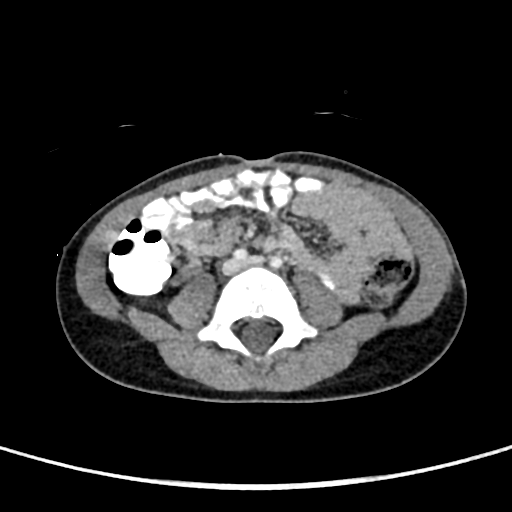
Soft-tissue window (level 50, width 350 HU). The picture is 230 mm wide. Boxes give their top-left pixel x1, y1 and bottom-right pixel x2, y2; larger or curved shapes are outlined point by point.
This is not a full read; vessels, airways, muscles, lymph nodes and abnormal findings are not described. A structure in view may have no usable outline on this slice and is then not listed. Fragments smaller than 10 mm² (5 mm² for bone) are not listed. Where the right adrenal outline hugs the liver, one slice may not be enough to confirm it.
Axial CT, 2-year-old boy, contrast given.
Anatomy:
[{"structure": "large bowel", "location": ["outline [136, 216, 141, 218, 145, 228, 158, 228, 169, 246, 168, 259, 171, 274, 162, 288, 152, 294, 130, 293, 118, 288, 113, 281, 108, 264, 108, 255, 115, 239, 128, 221]", "outline [386, 255, 402, 256, 411, 259, 414, 264, 414, 272, 390, 305, 382, 308, 370, 307, 366, 305, 361, 298, 362, 281, 370, 266, 377, 259]"]},
{"structure": "small bowel", "location": ["outline [269, 169, 278, 169, 291, 179, 308, 177, 347, 184, 372, 195, 399, 226, 411, 246, 412, 256, 398, 253, 378, 256, 361, 277, 359, 302, 346, 305, 318, 277, 298, 267, 285, 250, 263, 251, 262, 246, 271, 227, 268, 216, 260, 209, 235, 204, 212, 212, 192, 213, 195, 220, 211, 218, 214, 226, 232, 212, 239, 214, 242, 221, 233, 230, 233, 245, 228, 253, 212, 257, 204, 270, 172, 285, 170, 280, 174, 267, 169, 257, 170, 243, 160, 227, 145, 225, 141, 215, 143, 207, 155, 199, 204, 187, 245, 170]"]},
{"structure": "bone", "location": ["outline [256, 267, 275, 274, 283, 281, 295, 301, 299, 316, 316, 333, 301, 338, 292, 347, 282, 347, 269, 353, 283, 333, 284, 327, 277, 319, 264, 314, 260, 317, 240, 317, 229, 326, 248, 355, 236, 349, 222, 347, 215, 340, 200, 339, 198, 334, 212, 321, 227, 284, 235, 276]"]},
{"structure": "body surface (skin)", "location": ["outline [291, 151, 325, 154, 373, 171, 413, 195, 439, 222, 457, 257, 466, 290, 460, 327, 440, 358, 412, 380, 393, 389, 316, 403, 218, 403, 157, 395, 115, 383, 86, 364, 70, 344, 56, 304, 58, 265, 67, 243, 80, 226, 121, 193, 177, 164, 211, 155, 257, 158]"]}]